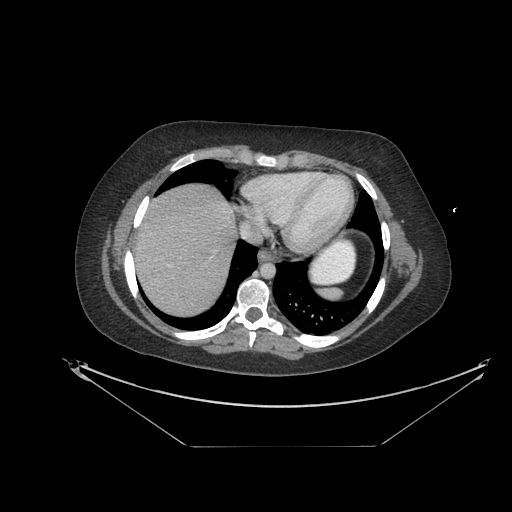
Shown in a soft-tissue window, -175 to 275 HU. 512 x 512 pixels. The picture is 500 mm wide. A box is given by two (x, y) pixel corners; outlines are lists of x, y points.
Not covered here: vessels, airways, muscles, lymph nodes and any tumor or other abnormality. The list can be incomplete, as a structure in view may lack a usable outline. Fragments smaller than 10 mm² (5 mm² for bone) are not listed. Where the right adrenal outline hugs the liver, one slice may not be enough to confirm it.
Pediatric CT, axial slice, girl, 16 years old, IV and oral contrast given.
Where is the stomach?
Outline (341, 239) (349, 240) (355, 248) (356, 262) (353, 271) (347, 279) (336, 284) (321, 285) (313, 283) (310, 278) (310, 267) (313, 261) (331, 244).
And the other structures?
- Liver: outline (190, 183) (214, 186) (228, 200) (238, 238) (227, 277) (216, 299) (198, 314) (178, 316) (156, 306) (142, 288) (136, 273) (134, 240) (151, 201) (168, 190)
- Right lung: outline (241, 240) (257, 249) (255, 254) (257, 265) (251, 273) (237, 285) (233, 304) (217, 322) (208, 327) (184, 329) (167, 323) (157, 314) (157, 312) (160, 312) (175, 318) (195, 318) (210, 310) (226, 287) (232, 258) (236, 246); outline (200, 160) (216, 160) (220, 162) (227, 170) (232, 170) (235, 173) (235, 176) (232, 179) (233, 186) (228, 195) (225, 195) (215, 184) (206, 183) (203, 181) (188, 181) (174, 185) (167, 189) (160, 189) (164, 182) (176, 171)
- Heart: outline (310, 169) (336, 170) (353, 184) (354, 204) (339, 230) (305, 255) (292, 252) (275, 228) (272, 229) (274, 233) (260, 245) (246, 241) (240, 234) (233, 206) (238, 179) (254, 171)
- Spinal canal: outline (251, 307) (258, 308) (262, 313) (261, 316) (254, 321) (251, 321) (246, 317) (246, 311)
- Esophagus: outline (260, 250) (271, 253) (280, 260) (278, 262) (271, 260) (261, 261) (258, 259) (257, 255)
- Left lung: outline (362, 191) (371, 199) (381, 232) (383, 262) (377, 282) (361, 310) (352, 319) (348, 321) (340, 318) (339, 326) (321, 333) (317, 333) (312, 327) (308, 330) (301, 329) (282, 312) (274, 297) (274, 279) (278, 270) (276, 266) (283, 262) (304, 263) (307, 283) (319, 298) (333, 304) (353, 301) (368, 283) (376, 260) (372, 238) (363, 229) (350, 225)
- Left breast: outline (306, 127) (359, 131) (382, 136) (401, 153) (410, 175) (399, 181) (387, 181) (372, 175) (354, 163) (301, 149) (296, 145) (296, 135) (300, 129)
- Spleen: outline (317, 288) (338, 288) (343, 292) (343, 294) (338, 299) (333, 301) (319, 295) (316, 291)
- Bones: outline (128, 252) (132, 255) (134, 262) (135, 280) (137, 284) (135, 295) (133, 295) (130, 290) (124, 268) (124, 260); outline (145, 197) (148, 198) (147, 207) (139, 224) (134, 226) (134, 217) (141, 202); outline (191, 154) (193, 154) (193, 160) (190, 163) (172, 170) (171, 168) (177, 160); outline (253, 279) (260, 280) (267, 287) (269, 293) (267, 296) (266, 311) (269, 318) (281, 324) (283, 331) (280, 335) (266, 327) (260, 326) (251, 330) (255, 332) (255, 338) (250, 345) (249, 333) (251, 331) (241, 322) (236, 321) (235, 319) (239, 316) (238, 313) (234, 314) (227, 321) (222, 331) (207, 338) (187, 340) (176, 335) (180, 332) (204, 330) (220, 322) (234, 307) (236, 308) (238, 306) (238, 291) (243, 283) with a hole (251, 307) (257, 307) (262, 313) (262, 316) (254, 322) (250, 322) (245, 317) (246, 312); outline (261, 156) (273, 158) (275, 160) (275, 164) (265, 165) (259, 163) (258, 159); outline (304, 334) (313, 336) (334, 336) (337, 339) (326, 346) (316, 348) (304, 345) (296, 339); outline (357, 174) (359, 174) (369, 182) (375, 192) (375, 198) (372, 197) (363, 187) (358, 180); outline (381, 279) (383, 279) (384, 281) (384, 288) (382, 294) (375, 307) (370, 311) (367, 305) (368, 301); outline (383, 223) (386, 224) (390, 233) (390, 244) (387, 248) (384, 247) (382, 240)
- Skin surface: outline (182, 120) (362, 130) (391, 141) (405, 157) (445, 235) (451, 281) (440, 308) (396, 343) (368, 359) (330, 371) (283, 377) (240, 375) (191, 367) (138, 353) (101, 333) (82, 308) (74, 274) (76, 237) (84, 208) (104, 173) (136, 139) (152, 128)